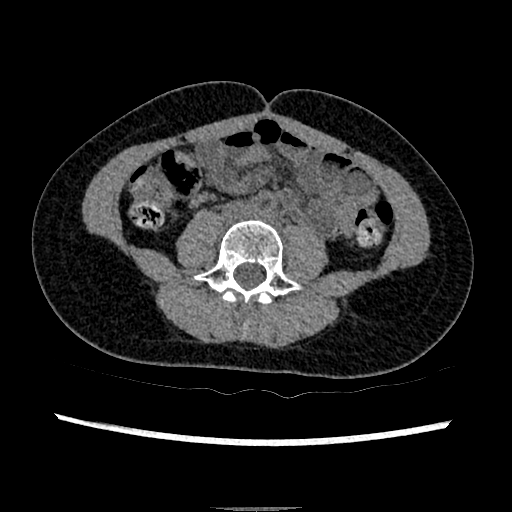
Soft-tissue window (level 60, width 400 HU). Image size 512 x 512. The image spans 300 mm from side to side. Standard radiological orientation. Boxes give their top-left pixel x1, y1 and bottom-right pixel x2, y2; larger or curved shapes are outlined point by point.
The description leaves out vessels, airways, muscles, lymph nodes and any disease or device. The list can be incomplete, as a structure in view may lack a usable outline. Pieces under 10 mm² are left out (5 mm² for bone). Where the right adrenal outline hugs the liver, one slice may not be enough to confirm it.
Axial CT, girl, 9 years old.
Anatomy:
| Structure | Location |
|---|---|
| Small bowel | outline [262, 118, 271, 118, 301, 138, 351, 158, 373, 177, 378, 195, 368, 206, 360, 205, 354, 211, 351, 237, 338, 235, 324, 239, 292, 219, 277, 199, 261, 198, 256, 192, 236, 195, 206, 184, 194, 146, 205, 139, 246, 130] |
| Large bowel | outline [169, 148, 184, 148, 197, 156, 201, 185, 185, 204, 167, 212, 165, 221, 160, 227, 144, 229, 137, 226, 128, 213, 132, 202, 128, 177, 137, 166, 156, 161, 161, 152]; x1=353 y1=200 x2=394 y2=248 |
| Bone | outline [250, 220, 262, 222, 276, 232, 282, 245, 281, 271, 287, 279, 299, 286, 298, 289, 275, 296, 266, 291, 271, 300, 267, 303, 259, 301, 260, 292, 252, 294, 246, 301, 244, 295, 233, 288, 227, 287, 218, 291, 206, 280, 194, 277, 207, 272, 218, 263, 222, 240, 228, 230, 235, 224] with a hole [244, 261, 262, 264, 267, 273, 266, 279, 249, 291, 242, 289, 233, 278, 234, 268]; x1=223 y1=292 x2=235 y2=301 |
| Body surface (skin) | outline [208, 81, 238, 82, 269, 96, 296, 89, 318, 90, 354, 102, 388, 123, 437, 173, 455, 199, 467, 225, 473, 271, 461, 312, 448, 331, 423, 355, 390, 373, 362, 379, 148, 365, 126, 361, 93, 347, 58, 317, 42, 291, 32, 254, 34, 215, 48, 181, 81, 145, 129, 111, 170, 90] |